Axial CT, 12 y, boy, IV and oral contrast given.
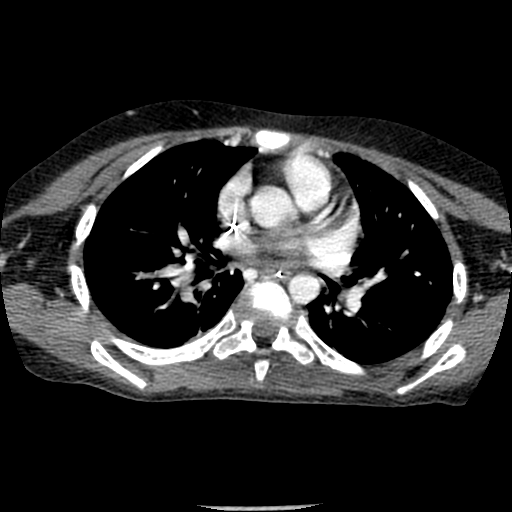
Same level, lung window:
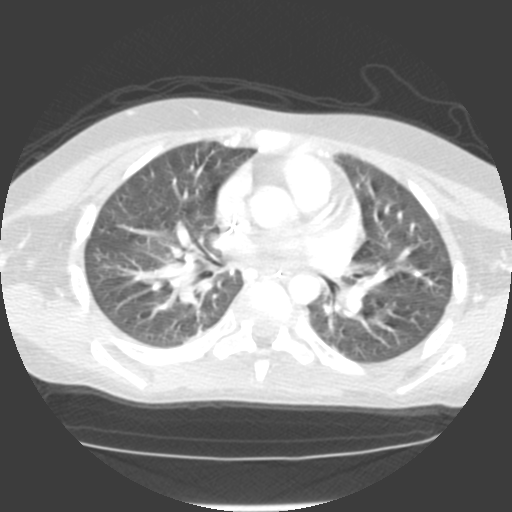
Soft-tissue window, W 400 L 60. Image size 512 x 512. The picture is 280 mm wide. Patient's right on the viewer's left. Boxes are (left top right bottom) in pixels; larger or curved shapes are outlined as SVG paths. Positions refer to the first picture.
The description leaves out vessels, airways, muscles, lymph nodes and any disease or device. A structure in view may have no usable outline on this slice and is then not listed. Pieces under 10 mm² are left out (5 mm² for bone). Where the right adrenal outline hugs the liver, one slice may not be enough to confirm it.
Structures:
Spinal canal: (253 316 273 337). Right lung at outline M200 140H215L231 148H253L255 151L217 193L215 222L219 232L211 238V246L221 255L223 265L219 267L207 262L186 228L178 222L175 234L179 243L170 246L171 256L163 265L131 273L134 280L149 283L153 290H158L163 281L169 283L172 291L164 302L154 308L155 311L167 309L176 298L199 308L213 285L214 277L223 272L232 276L239 271L243 284L219 320L210 327H199L195 334L179 345H149L120 330L96 304L86 279L84 246L102 205L121 184L167 150Z; (197 261 213 280). The left lung is at outline M340 153L376 166L410 191L439 230L452 266L451 297L434 329L415 347L377 363H358L326 343L310 324L307 307L320 294L328 292L326 281L329 279L339 286V290L335 300L324 304L323 310L327 314L336 312L354 317L362 306L364 295L388 276L380 267L352 285L343 281L356 268L352 256L364 238V230L354 191L334 161Z. The heart is at outline M278 152H310L329 158L351 186L359 205L360 232L352 253L337 267L311 270L247 264L229 257L220 249L215 234L218 192L246 162L260 155Z. Esophagus: (275 269 284 279). Skeleton: outline M73 265L81 270L88 292L87 309L84 312H82V305L73 290L71 281L72 272L69 268Z; outline M91 205L95 208V216L93 222L87 235L76 245L78 241V238L76 236V229L87 208Z; outline M94 341H97L115 361L123 368L141 379L145 383V385L141 388L110 367L101 364L93 356L91 351V344Z; outline M230 311L234 317V328L220 336L201 356L195 359L159 365L147 364L128 355L112 341L114 339H119L139 346L160 350L178 348L204 336L217 326Z; outline M157 146H159L161 149L155 155L133 172L125 176L127 169L133 163Z; outline M243 321H250L252 323L251 338L255 343V347L251 351L241 349L220 359L213 352L216 344L225 338H228L237 333L241 329V324Z; (251 281 291 317); (255 361 267 379); (256 130 288 151); outline M283 327L287 329L290 341L298 343L313 354V358L311 361L302 363L288 350H278L273 347L272 344L276 339L279 331Z; outline M301 315L305 319L309 328L323 343L347 360L354 363L360 370L357 373L343 372L323 363L309 343L301 337L296 331L298 318Z; outline M455 344H458L465 352L463 358L460 361L452 367L435 372L402 393L398 392L399 388L407 386L425 375Z; outline M410 182L416 185L428 198L437 212V217H433L414 194L409 186Z; outline M447 321L451 322L452 326L446 338L432 354L424 357L423 355L426 342L431 335Z; (453 263 466 301). Outer skin contour: outline M176 99L213 100L292 114L386 119L436 136L481 160L495 172L510 211V301L489 360L463 401L452 405L405 407L227 399L147 402L127 399L87 385L50 381L27 367L1 301V212L12 186L33 166L102 120L145 104Z.